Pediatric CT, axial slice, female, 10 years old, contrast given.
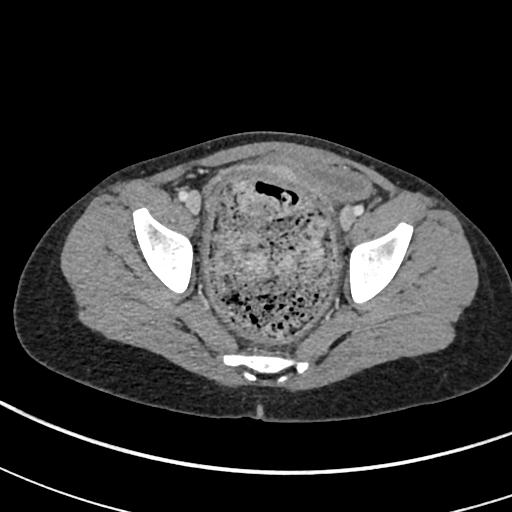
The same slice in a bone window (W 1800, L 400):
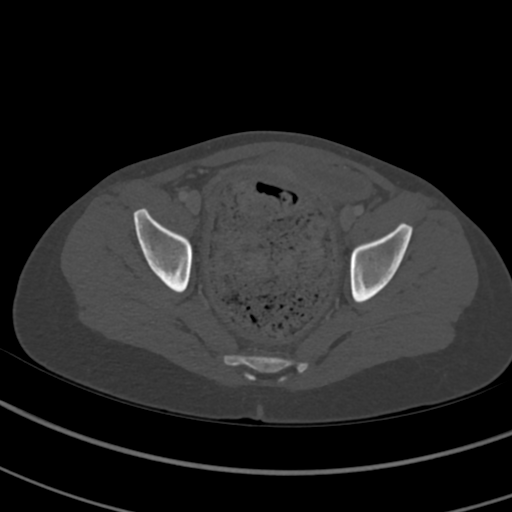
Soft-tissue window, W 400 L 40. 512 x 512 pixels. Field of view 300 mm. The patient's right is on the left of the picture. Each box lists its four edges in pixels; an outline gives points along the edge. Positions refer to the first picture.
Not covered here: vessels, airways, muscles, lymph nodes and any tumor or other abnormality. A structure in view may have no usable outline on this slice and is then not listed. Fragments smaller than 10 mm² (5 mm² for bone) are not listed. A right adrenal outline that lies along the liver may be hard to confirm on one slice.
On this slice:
| Structure | Location |
|---|---|
| Rectum | outline (239, 168) (275, 172) (313, 192) (329, 211) (339, 237) (340, 276) (335, 295) (316, 324) (288, 346) (267, 347) (237, 336) (214, 313) (204, 289) (200, 236) (205, 199) (224, 174) |
| Urinary bladder | outline (271, 153) (290, 155) (358, 172) (370, 180) (373, 187) (372, 193) (368, 197) (358, 201) (337, 201) (284, 163) (259, 160) (261, 157) |
| Skeleton | outline (143, 207) (157, 222) (184, 236) (191, 245) (190, 277) (186, 288) (182, 292) (175, 292) (170, 289) (152, 271) (144, 257) (133, 221) (133, 213); left=224, top=355, right=292, bottom=371; left=297, top=362, right=307, bottom=372; outline (402, 222) (412, 227) (412, 233) (395, 273) (387, 284) (371, 298) (361, 303) (354, 301) (349, 275) (350, 256) (353, 249) (360, 244) (384, 236) |
| Outer skin contour | outline (261, 130) (305, 134) (347, 146) (421, 178) (456, 206) (486, 236) (510, 270) (510, 366) (482, 387) (440, 403) (347, 421) (270, 423) (253, 419) (199, 419) (137, 405) (63, 377) (27, 354) (13, 321) (18, 282) (39, 240) (71, 205) (111, 174) (137, 162) (221, 136) |